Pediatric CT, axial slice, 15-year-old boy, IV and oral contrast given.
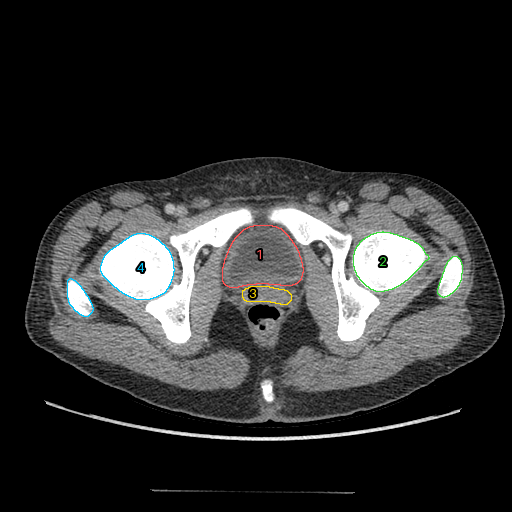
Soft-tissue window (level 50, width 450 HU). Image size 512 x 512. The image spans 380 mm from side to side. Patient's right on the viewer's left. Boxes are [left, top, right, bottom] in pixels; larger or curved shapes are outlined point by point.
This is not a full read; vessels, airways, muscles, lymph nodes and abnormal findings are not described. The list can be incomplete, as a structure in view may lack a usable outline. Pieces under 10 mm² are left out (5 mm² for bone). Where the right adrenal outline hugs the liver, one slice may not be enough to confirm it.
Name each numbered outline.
1: urinary bladder
2: left proximal femur
3: prostate
4: right proximal femur
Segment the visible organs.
[{"structure": "right proximal femur", "location": ["[67, 278, 93, 316]", "outline 136,233 149,234 158,239 169,250 173,260 174,271 168,288 164,293 150,299 135,299 122,293 100,271 104,255"]},
{"structure": "urinary bladder", "location": ["outline 253,225 276,226 289,236 299,252 303,267 301,279 297,283 292,285 257,283 238,287 229,287 223,283 222,267 232,241 243,229"]},
{"structure": "prostate", "location": ["[242, 286, 291, 304]"]},
{"structure": "rectum", "location": ["[244, 303, 283, 343]"]},
{"structure": "left proximal femur", "location": ["outline 382,231 413,240 423,248 429,258 400,285 384,291 375,291 366,286 356,275 353,254 362,239", "[437, 256, 462, 297]"]},
{"structure": "other bones", "location": ["outline 241,209 250,213 251,221 239,226 223,245 216,247 206,243 197,251 193,265 194,283 188,307 191,334 183,343 170,341 160,321 145,310 152,299 167,293 175,284 181,282 182,263 177,249 170,242 170,237 184,234 211,219", "[262, 382, 272, 401]", "outline 286,208 304,212 341,234 351,236 344,260 345,278 347,280 352,277 359,286 367,287 379,301 366,318 364,330 357,339 344,341 337,334 338,301 331,277 333,257 330,248 320,239 314,239 306,245 302,244 283,223 270,218 274,210"]},
{"structure": "outer skin contour", "location": ["outline 262,157 300,160 340,172 407,174 429,180 452,194 475,220 501,289 503,317 497,337 489,349 466,365 380,409 309,423 236,425 146,403 93,379 32,340 26,328 26,304 36,256 48,226 65,206 88,192 113,184 161,180 216,162"]}]